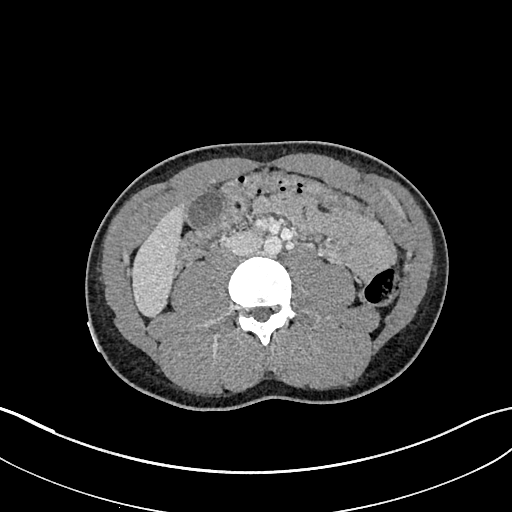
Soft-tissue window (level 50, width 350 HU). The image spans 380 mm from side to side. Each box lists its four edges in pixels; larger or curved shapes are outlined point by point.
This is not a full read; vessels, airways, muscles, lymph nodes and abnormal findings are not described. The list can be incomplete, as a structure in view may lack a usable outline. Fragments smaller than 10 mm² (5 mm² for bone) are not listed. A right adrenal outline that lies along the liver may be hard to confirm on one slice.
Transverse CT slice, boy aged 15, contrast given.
On this slice:
Liver at outline (180, 204) (184, 206) (182, 226) (167, 300) (160, 312) (147, 316) (138, 309) (134, 298) (135, 258) (163, 216). The large intestine is at outline (254, 171) (289, 172) (319, 181) (362, 201) (373, 210) (375, 216) (322, 203) (291, 191) (262, 193) (251, 200) (248, 212) (240, 221) (213, 238) (201, 254) (176, 276) (183, 235) (190, 230) (206, 230) (213, 227) (222, 218) (227, 206) (218, 188) (236, 176); left=361, top=267, right=401, bottom=307. Gallbladder at left=186, top=190, right=224, bottom=228. The small intestine is at outline (278, 192) (310, 198) (318, 203) (321, 211) (341, 208) (373, 219) (391, 238) (396, 249) (396, 260) (374, 272) (362, 283) (358, 282) (346, 265) (330, 257) (329, 245) (323, 236) (302, 235) (281, 215) (253, 213) (252, 203) (256, 197). The bones are at outline (253, 257) (276, 261) (287, 272) (291, 282) (289, 307) (294, 314) (292, 317) (288, 316) (284, 324) (270, 334) (266, 344) (263, 344) (251, 330) (242, 329) (239, 318) (241, 316) (252, 317) (258, 322) (265, 322) (282, 306) (277, 303) (272, 306) (256, 305) (246, 308) (231, 298) (228, 289) (230, 278) (236, 268). Skin surface: outline (295, 140) (338, 144) (381, 160) (421, 193) (437, 217) (447, 249) (447, 284) (437, 320) (417, 356) (385, 385) (336, 403) (266, 399) (235, 409) (198, 411) (167, 403) (129, 385) (113, 371) (96, 347) (86, 308) (88, 255) (110, 207) (137, 177) (176, 154) (216, 144).